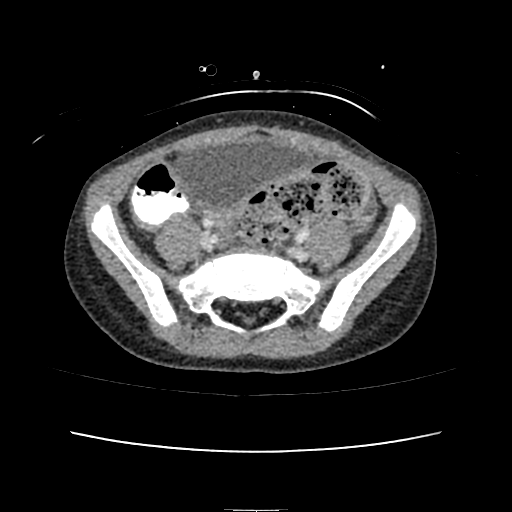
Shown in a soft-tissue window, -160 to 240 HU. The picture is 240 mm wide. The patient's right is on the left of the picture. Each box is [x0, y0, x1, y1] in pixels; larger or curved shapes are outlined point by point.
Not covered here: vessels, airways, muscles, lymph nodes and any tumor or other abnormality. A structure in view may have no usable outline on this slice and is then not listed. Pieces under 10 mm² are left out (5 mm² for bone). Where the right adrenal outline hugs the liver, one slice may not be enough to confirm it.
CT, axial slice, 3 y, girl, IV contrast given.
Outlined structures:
- Large bowel: outline 155,161 163,161 171,166 175,179 189,203 189,210 185,214 171,217 158,230 147,231 134,221 129,202 133,185 139,174 148,164; outline 327,159 345,162 369,179 376,199 376,215 367,230 354,233 346,221 328,217 306,223 286,238 271,243 250,245 238,237 234,217 246,200 262,188 305,172; area 23.6 cm²
- Bladder: outline 250,137 269,138 303,148 314,154 315,161 302,171 264,185 230,209 209,209 195,201 179,179 179,156 196,146; area 14.7 cm²
- Bone: outline 106,204 111,210 118,233 130,253 159,278 165,296 175,314 176,321 168,325 162,325 154,318 137,281 115,253 92,231 91,225 94,215; outline 240,253 267,255 290,262 305,276 319,282 320,287 314,294 313,302 303,312 291,314 282,324 263,330 264,326 273,323 287,311 288,305 282,297 240,300 221,295 214,298 209,305 211,310 223,322 242,331 217,325 207,312 192,310 178,287 180,280 207,262; outline 398,204 403,205 414,218 415,227 413,231 399,248 361,285 348,306 341,323 330,331 321,327 319,323 322,315 339,282 361,266 374,253 385,235 394,208
- Body surface (skin): outline 232,109 283,110 323,122 403,169 421,186 435,224 435,272 420,314 396,341 346,363 297,373 177,369 151,363 128,352 84,311 67,278 64,249 74,206 89,178 108,162 178,124